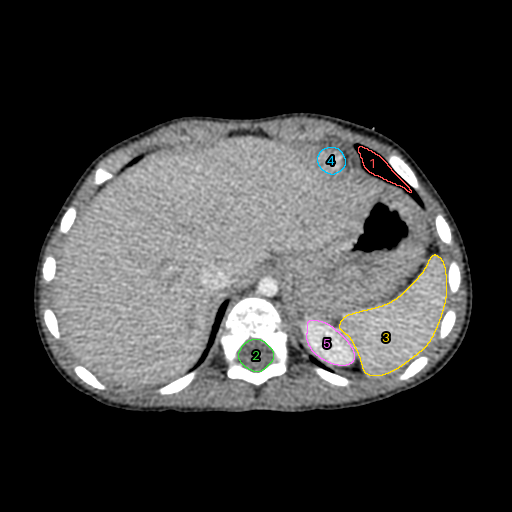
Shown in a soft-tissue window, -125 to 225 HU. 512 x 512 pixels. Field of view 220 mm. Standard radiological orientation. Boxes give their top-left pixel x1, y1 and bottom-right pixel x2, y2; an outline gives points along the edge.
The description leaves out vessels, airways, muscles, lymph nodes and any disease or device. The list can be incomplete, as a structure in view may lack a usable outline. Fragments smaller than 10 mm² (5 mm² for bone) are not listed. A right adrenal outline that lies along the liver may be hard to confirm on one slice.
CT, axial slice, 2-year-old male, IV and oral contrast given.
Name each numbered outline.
1: left lung
2: spinal canal
3: spleen
4: heart
5: left kidney
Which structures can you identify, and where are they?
| Label | Position |
|---|---|
| Spinal canal | outline [251, 339, 260, 339, 264, 341, 273, 351, 272, 361, 261, 371, 253, 371, 248, 369, 240, 362, 238, 358, 238, 352, 241, 346] |
| Left lung | outline [359, 146, 367, 148, 379, 155, 409, 187, 411, 192, 407, 191, 399, 185, 396, 185, 369, 172, 364, 167, 362, 159, 358, 152]; 1.5 cm² |
| Heart | outline [327, 147, 338, 148, 345, 158, 344, 167, 334, 174, 330, 174, 322, 170, 317, 162, 317, 156, 319, 152]; 1.2 cm² |
| Liver | outline [230, 138, 279, 142, 301, 153, 323, 176, 368, 176, 379, 180, 382, 185, 353, 225, 338, 239, 315, 249, 272, 250, 260, 255, 248, 276, 219, 302, 201, 353, 182, 372, 166, 380, 145, 383, 122, 382, 101, 374, 74, 352, 64, 334, 58, 311, 59, 266, 74, 225, 107, 184, 143, 159, 170, 148]; 84.8 cm² |
| Spleen | outline [434, 254, 441, 258, 445, 267, 446, 297, 433, 336, 421, 351, 398, 368, 382, 375, 365, 373, 352, 341, 339, 328, 340, 321, 348, 314, 395, 299, 418, 277]; 12.3 cm² |
| Stomach | outline [384, 186, 406, 194, 425, 214, 426, 245, 419, 265, 399, 288, 377, 301, 337, 314, 321, 314, 306, 309, 295, 294, 298, 266, 343, 240]; 18.8 cm² |
| Left kidney | outline [309, 320, 325, 322, 338, 331, 352, 347, 354, 352, 353, 361, 346, 365, 338, 365, 330, 363, 316, 355, 311, 350, 306, 339, 307, 322]; 2.8 cm² |
| Bones | x1=43 y1=257 x2=55 y2=280; x1=44 y1=310 x2=59 y2=337; x1=60 y1=208 x2=75 y2=232; x1=75 y1=366 x2=103 y2=388; x1=95 y1=169 x2=111 y2=183; x1=160 y1=373 x2=193 y2=393; outline [246, 298, 259, 298, 268, 302, 277, 312, 280, 320, 276, 323, 277, 326, 273, 331, 275, 333, 280, 331, 286, 336, 284, 343, 286, 353, 283, 363, 285, 371, 279, 375, 273, 375, 259, 384, 241, 378, 231, 378, 228, 376, 228, 371, 232, 366, 237, 365, 251, 372, 259, 373, 280, 361, 273, 349, 260, 337, 250, 335, 230, 360, 226, 356, 221, 340, 222, 337, 231, 334, 231, 329, 226, 326, 229, 314, 239, 302]; x1=317 y1=369 x2=347 y2=385; x1=390 y1=156 x2=417 y2=187; x1=401 y1=357 x2=427 y2=379; x1=436 y1=216 x2=450 y2=242; x1=441 y1=311 x2=455 y2=337; x1=448 y1=263 x2=460 y2=291 |
| Skin surface | outline [296, 112, 340, 118, 385, 137, 411, 158, 447, 207, 466, 251, 472, 302, 463, 339, 446, 364, 425, 381, 372, 403, 295, 412, 127, 410, 102, 403, 69, 383, 56, 369, 41, 341, 34, 311, 34, 281, 46, 234, 88, 166, 115, 144, 172, 119, 190, 116, 254, 118] |